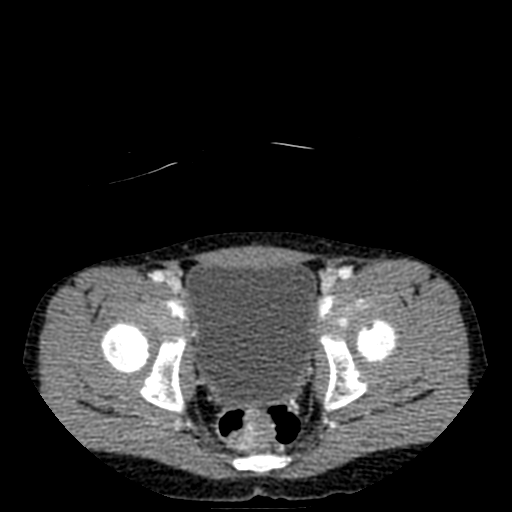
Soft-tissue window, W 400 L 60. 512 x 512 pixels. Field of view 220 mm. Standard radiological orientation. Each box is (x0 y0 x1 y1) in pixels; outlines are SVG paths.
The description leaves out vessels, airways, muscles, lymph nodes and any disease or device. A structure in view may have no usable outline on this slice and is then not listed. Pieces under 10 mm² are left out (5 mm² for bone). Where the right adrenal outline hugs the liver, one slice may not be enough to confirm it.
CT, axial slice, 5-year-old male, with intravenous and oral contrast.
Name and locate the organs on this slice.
| Structure | Location |
|---|---|
| Right femoral head | outline M122 324L135 327L144 336L147 343V357L140 366L134 369H121L114 366L109 361L103 350L102 344L105 333L114 326Z |
| Urinary bladder | outline M199 265L236 270L301 266L312 274V344L307 367L295 391L275 399L217 398L201 374L196 358L188 277Z |
| Rectum | outline M268 402L291 404L303 418V432L292 447L269 453H241L231 449L217 437L214 419L222 408L237 404Z |
| Left femoral head | outline M374 320H382L387 322L393 328L395 337V345L393 350L383 360L376 362H372L366 359L360 353L357 346V337L359 332L366 324Z |
| Other bones | outline M178 338H182L185 344L181 353L177 375L182 407L179 411H176L160 407L148 401L141 394L140 390L145 385V380L152 372L162 344L164 342L175 343Z; (167 301 184 318); outline M258 455H271L289 458V460L287 459L285 461V464L281 467H272L263 471H257L253 469H238L233 463L236 459H243Z; (320 296 332 316); outline M323 336H328L332 340H342L345 343L354 364V368L359 373L357 380L366 385L365 391L355 399L345 405L333 409H328L325 402L330 379V365L324 345L321 342Z; (339 318 346 325) |
| Skin surface | outline M248 230L306 233L409 254L447 273L461 286L472 304L484 347L483 368L473 389L452 419L428 444L396 469L363 487L310 500L257 501L237 505L167 495L125 475L85 446L52 410L28 370L25 342L32 316L48 289L65 276L109 258L199 236Z |